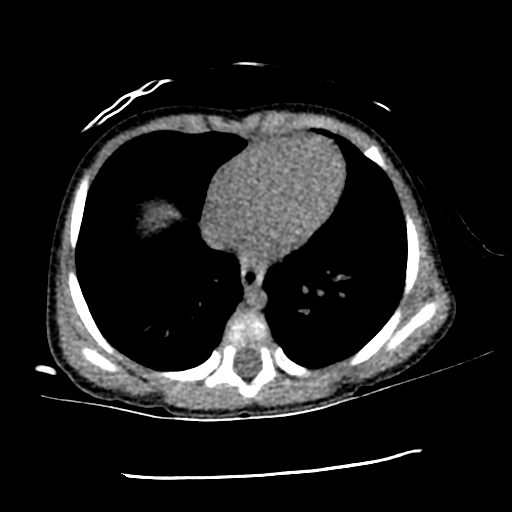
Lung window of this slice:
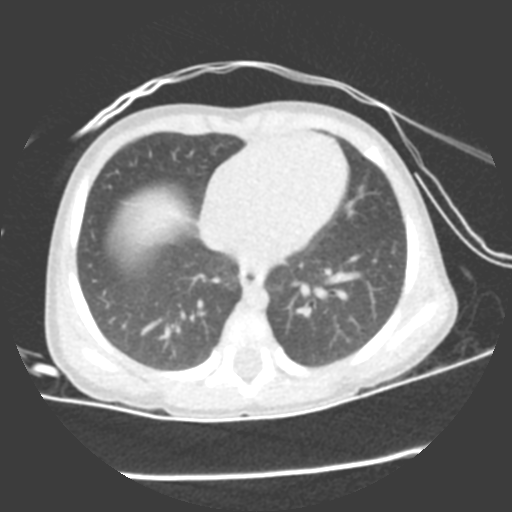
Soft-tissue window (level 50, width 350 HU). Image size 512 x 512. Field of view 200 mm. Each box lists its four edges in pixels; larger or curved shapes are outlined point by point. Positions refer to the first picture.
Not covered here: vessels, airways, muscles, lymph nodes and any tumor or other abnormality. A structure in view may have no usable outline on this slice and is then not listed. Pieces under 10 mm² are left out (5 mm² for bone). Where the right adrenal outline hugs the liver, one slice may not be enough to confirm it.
Transverse CT slice, boy, younger than 2 years.
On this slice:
Right lung: outline (153, 132) (218, 132) (232, 134) (244, 142) (211, 174) (197, 218) (192, 218) (178, 199) (163, 190) (148, 191) (126, 201) (121, 214) (119, 233) (136, 252) (165, 242) (192, 224) (197, 229) (198, 238) (210, 250) (230, 256) (239, 267) (237, 277) (241, 298) (223, 324) (217, 344) (206, 359) (184, 369) (155, 369) (115, 347) (92, 316) (76, 266) (76, 247) (86, 199) (100, 169) (119, 148). Liver at left=127, top=195, right=186, bottom=244. Heart at outline (292, 132) (310, 132) (330, 138) (341, 152) (345, 182) (330, 214) (304, 242) (275, 259) (263, 260) (209, 246) (202, 236) (200, 222) (208, 187) (216, 171) (252, 144). Spinal canal: left=234, top=349, right=261, bottom=377. The esophagus is at left=241, top=258, right=266, bottom=289. Left lung at outline (334, 136) (344, 138) (387, 177) (405, 225) (405, 276) (392, 313) (368, 341) (346, 357) (310, 367) (291, 359) (272, 334) (266, 318) (270, 298) (264, 281) (271, 268) (284, 264) (290, 255) (301, 250) (332, 217) (346, 191) (348, 163) with a hole (327, 269) (333, 275) (339, 271) (358, 275) (351, 280) (331, 283) (325, 272). The bones are at outline (70, 274) (72, 274) (75, 277) (91, 318) (101, 337) (111, 349) (110, 352) (107, 351) (96, 341) (84, 325) (77, 312) (69, 287); left=70, top=181, right=87, bottom=245; left=83, top=348, right=115, bottom=370; outline (227, 346) (232, 346) (235, 349) (232, 369) (247, 386) (253, 383) (263, 367) (262, 348) (265, 348) (269, 352) (275, 375) (263, 384) (251, 397) (244, 396) (236, 385) (234, 386) (224, 382) (209, 387) (206, 384) (205, 377) (182, 381) (164, 375) (165, 373) (182, 372) (195, 368) (209, 359) (215, 351) (219, 354) (219, 362) (206, 376) (207, 378) (210, 377) (222, 364) (224, 349); left=252, top=321, right=263, bottom=333; left=275, top=348, right=305, bottom=375; outline (397, 312) (399, 313) (399, 317) (396, 326) (391, 335) (377, 351) (363, 361) (352, 363) (352, 361) (358, 353); left=365, top=146, right=383, bottom=165; outline (432, 303) (435, 306) (433, 314) (422, 324) (416, 327) (395, 347) (388, 348) (390, 340) (421, 309) (426, 305); left=406, top=219, right=419, bottom=290. Skin surface at outline (278, 102) (315, 104) (348, 114) (368, 126) (397, 157) (423, 203) (453, 296) (453, 317) (442, 338) (418, 363) (396, 377) (340, 403) (281, 417) (192, 421) (152, 409) (107, 401) (79, 389) (58, 368) (51, 354) (46, 331) (46, 290) (52, 242) (62, 203) (87, 153) (109, 126) (142, 110) (164, 106) (239, 109).